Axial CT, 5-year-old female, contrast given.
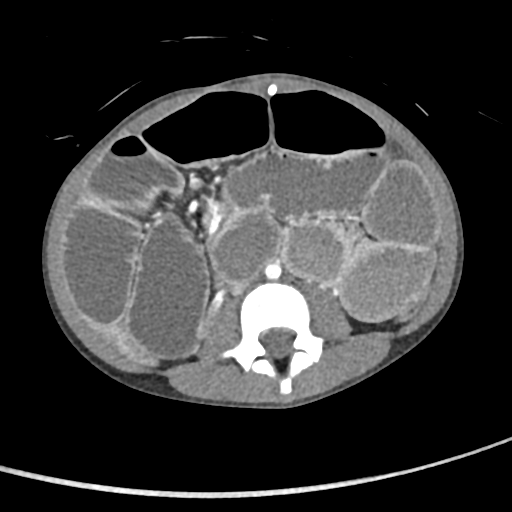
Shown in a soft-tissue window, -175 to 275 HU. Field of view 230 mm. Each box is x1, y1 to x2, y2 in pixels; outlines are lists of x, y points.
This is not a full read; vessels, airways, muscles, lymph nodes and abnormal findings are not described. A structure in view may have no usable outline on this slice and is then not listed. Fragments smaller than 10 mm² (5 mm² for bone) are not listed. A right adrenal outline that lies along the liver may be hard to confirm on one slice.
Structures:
- Small bowel: outline [307, 87, 330, 91, 368, 112, 383, 126, 391, 152, 415, 163, 431, 182, 439, 202, 441, 227, 434, 249, 433, 272, 420, 291, 391, 317, 381, 321, 363, 321, 346, 311, 335, 284, 301, 277, 275, 258, 247, 281, 217, 290, 211, 288, 205, 325, 197, 343, 189, 352, 172, 358, 163, 358, 145, 349, 119, 322, 96, 325, 85, 318, 64, 284, 60, 244, 74, 196, 108, 145, 119, 136, 140, 130, 208, 90, 240, 89, 265, 94]
- Large bowel: outline [114, 324, 121, 326, 137, 346, 153, 356, 158, 363, 152, 366, 133, 358, 111, 344, 98, 334, 93, 328, 108, 327]; outline [427, 285, 429, 285, 427, 297, 418, 311, 409, 319, 400, 322, 395, 322, 394, 320, 396, 316, 405, 309]
- Bone: outline [267, 283, 291, 286, 301, 294, 309, 315, 309, 331, 322, 340, 318, 360, 291, 378, 289, 393, 281, 392, 280, 383, 290, 375, 293, 355, 303, 351, 293, 346, 297, 336, 293, 329, 269, 327, 258, 335, 257, 339, 265, 353, 253, 360, 266, 360, 273, 369, 273, 376, 258, 373, 251, 368, 246, 371, 233, 356, 223, 355, 237, 346, 242, 339, 241, 310, 245, 298, 258, 286]
- Body surface (skin): outline [247, 74, 284, 74, 302, 78, 362, 100, 393, 117, 426, 147, 443, 170, 453, 190, 462, 227, 463, 261, 459, 284, 436, 326, 413, 348, 369, 377, 324, 398, 288, 408, 256, 409, 192, 403, 153, 395, 117, 381, 88, 361, 67, 338, 48, 301, 42, 271, 43, 235, 52, 202, 69, 172, 86, 152, 134, 111, 173, 93, 175, 89]